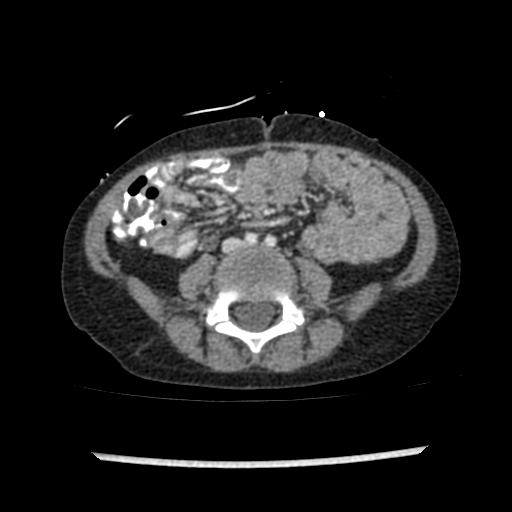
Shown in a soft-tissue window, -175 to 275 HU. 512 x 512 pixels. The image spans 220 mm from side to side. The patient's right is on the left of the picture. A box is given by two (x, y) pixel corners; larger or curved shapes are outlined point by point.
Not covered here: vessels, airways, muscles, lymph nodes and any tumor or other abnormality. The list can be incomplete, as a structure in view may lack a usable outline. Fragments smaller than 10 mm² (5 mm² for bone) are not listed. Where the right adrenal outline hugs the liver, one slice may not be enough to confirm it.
CT, axial slice, boy, 2 years old, contrast-enhanced.
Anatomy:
[{"structure": "large intestine", "location": ["outline (158, 160) (163, 162) (159, 167) (159, 173) (166, 180) (167, 185) (159, 202) (159, 209) (151, 216) (155, 228) (146, 236) (147, 246) (139, 246) (132, 241) (113, 241) (110, 234) (110, 221) (125, 188) (137, 174)", "(240, 216)-(291, 227)"]},
{"structure": "small intestine", "location": ["outline (321, 150) (364, 160) (379, 168) (386, 180) (400, 186) (411, 216) (405, 241) (396, 255) (381, 257) (378, 263) (334, 261) (324, 264) (304, 244) (300, 238) (302, 228) (317, 220) (318, 212) (328, 205) (330, 199) (335, 200) (348, 216) (352, 214) (352, 196) (347, 190) (318, 183) (305, 173) (301, 179) (307, 187) (295, 203) (239, 202) (216, 187) (186, 185) (184, 180) (190, 174) (206, 172) (190, 167) (176, 176) (174, 184) (179, 190) (195, 196) (201, 204) (189, 207) (173, 202) (170, 208) (187, 214) (175, 232) (177, 235) (199, 228) (195, 249) (185, 259) (153, 253) (148, 236) (157, 227) (153, 216) (160, 210) (168, 186) (168, 180) (160, 172) (163, 164) (176, 159) (213, 156) (228, 158) (236, 166) (244, 167) (249, 158) (261, 157) (269, 151) (305, 151) (309, 157)"]},
{"structure": "bones", "location": ["outline (229, 291) (236, 292) (237, 297) (227, 306) (228, 320) (242, 330) (254, 333) (263, 332) (282, 320) (283, 305) (276, 298) (278, 293) (287, 295) (295, 307) (301, 311) (303, 321) (299, 325) (297, 324) (292, 331) (281, 333) (270, 338) (260, 347) (259, 351) (254, 352) (239, 337) (217, 331) (215, 327) (219, 323) (218, 322) (210, 325) (206, 320) (208, 310) (214, 305) (219, 294)"]},
{"structure": "skin surface", "location": ["outline (292, 113) (324, 116) (370, 136) (411, 165) (433, 187) (450, 216) (459, 247) (459, 284) (451, 305) (426, 336) (403, 356) (371, 373) (342, 381) (294, 389) (229, 391) (159, 383) (130, 373) (74, 323) (64, 303) (62, 252) (74, 212) (107, 175) (172, 132) (219, 118)"]}]